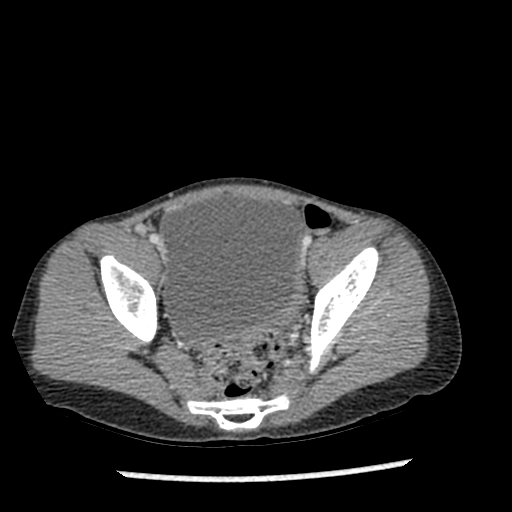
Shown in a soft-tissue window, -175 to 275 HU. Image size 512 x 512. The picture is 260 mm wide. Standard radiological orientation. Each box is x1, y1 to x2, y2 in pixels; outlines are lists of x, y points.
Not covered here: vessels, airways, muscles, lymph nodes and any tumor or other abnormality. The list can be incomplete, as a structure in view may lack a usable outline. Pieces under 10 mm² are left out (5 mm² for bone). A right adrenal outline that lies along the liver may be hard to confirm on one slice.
Axial CT, 7 y, girl, IV and oral contrast given.
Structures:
- Large intestine: x1=301 y1=201 x2=335 y2=231
- Urinary bladder: outline [228, 194, 265, 198, 290, 206, 301, 215, 303, 228, 297, 250, 297, 293, 290, 308, 276, 319, 193, 343, 176, 332, 165, 310, 167, 251, 160, 233, 160, 221, 165, 212, 177, 206]
- Rectum: outline [259, 328, 270, 328, 282, 335, 285, 350, 281, 360, 246, 396, 232, 399, 217, 397, 208, 387, 202, 374, 203, 351, 216, 340]
- Skeleton: outline [106, 255, 113, 256, 118, 262, 139, 274, 151, 287, 156, 299, 156, 329, 149, 341, 141, 340, 135, 336, 114, 315, 101, 277, 100, 261]; outline [282, 395, 284, 395, 289, 402, 287, 408, 277, 409, 265, 414, 254, 428, 237, 427, 225, 429, 220, 426, 213, 416, 209, 414, 192, 413, 188, 407, 189, 401, 220, 402, 255, 398, 267, 402]; outline [369, 247, 377, 252, 378, 258, 370, 286, 333, 338, 333, 342, 328, 344, 327, 350, 320, 356, 316, 367, 311, 371, 311, 350, 307, 348, 312, 344, 310, 342, 311, 323, 315, 297, 358, 254]
- Outer skin contour: outline [215, 178, 258, 178, 278, 182, 323, 201, 385, 214, 412, 231, 437, 262, 457, 311, 461, 355, 452, 379, 438, 391, 350, 425, 282, 439, 204, 443, 165, 441, 121, 431, 50, 403, 32, 379, 15, 338, 20, 303, 38, 261, 58, 240, 90, 220, 132, 208, 182, 186]